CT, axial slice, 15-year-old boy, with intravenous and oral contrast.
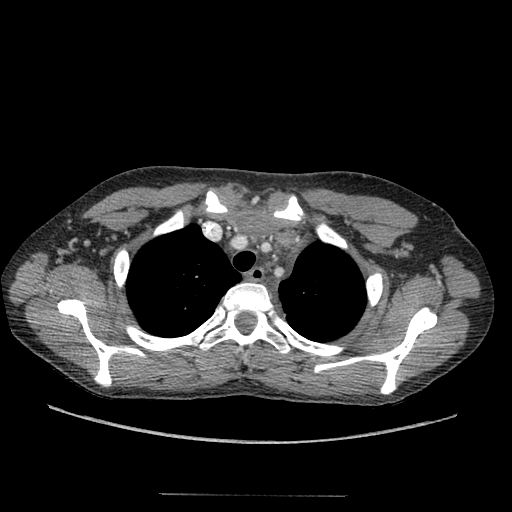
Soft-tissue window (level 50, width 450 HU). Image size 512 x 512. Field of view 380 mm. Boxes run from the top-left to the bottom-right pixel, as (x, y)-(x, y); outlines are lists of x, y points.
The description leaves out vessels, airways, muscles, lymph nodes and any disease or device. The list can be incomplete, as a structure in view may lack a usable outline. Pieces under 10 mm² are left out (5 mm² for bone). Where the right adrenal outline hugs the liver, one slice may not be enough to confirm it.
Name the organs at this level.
Spinal canal, right lung, left lung and esophagus.
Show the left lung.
Outline (316, 241) (334, 246) (346, 254) (357, 267) (365, 290) (365, 304) (355, 324) (346, 333) (327, 341) (315, 341) (299, 333) (288, 322) (280, 298) (280, 284) (292, 274) (303, 251).
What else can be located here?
- Spinal canal: outline (246, 312) (252, 314) (255, 317) (256, 322) (255, 326) (250, 331) (243, 332) (238, 329) (236, 320) (239, 315)
- Right lung: outline (191, 224) (198, 226) (202, 236) (221, 249) (240, 279) (225, 291) (213, 312) (194, 329) (172, 337) (156, 335) (140, 324) (128, 300) (126, 283) (130, 268) (136, 255) (149, 242)
- Esophagus: outline (254, 268) (262, 269) (264, 273) (263, 279) (253, 282) (247, 280) (244, 274)
- Bones: outline (68, 299) (76, 299) (84, 302) (83, 305) (86, 310) (88, 327) (96, 339) (107, 346) (118, 348) (131, 347) (139, 350) (144, 354) (140, 356) (137, 354) (130, 354) (125, 351) (113, 353) (108, 359) (108, 371) (111, 378) (111, 382) (108, 385) (100, 383) (95, 379) (99, 370) (99, 358) (95, 348) (87, 338) (81, 322) (71, 314) (61, 313) (57, 307) (57, 305) (62, 300); outline (122, 250) (127, 252) (129, 264) (125, 279) (120, 286) (118, 285) (114, 275) (114, 264) (117, 255); outline (220, 307) (224, 311) (224, 316) (216, 325) (207, 330) (196, 344) (183, 344) (167, 350) (151, 350) (136, 343) (127, 332) (127, 328) (130, 326) (150, 336) (168, 339) (179, 338) (186, 336) (197, 329) (211, 318) (216, 310); outline (180, 211) (183, 216) (183, 225) (181, 227) (166, 232) (157, 234) (154, 233) (160, 225) (168, 221); outline (250, 283) (259, 284) (265, 288) (272, 306) (263, 312) (266, 321) (285, 339) (287, 336) (274, 322) (276, 317) (307, 340) (337, 346) (341, 350) (330, 356) (321, 356) (288, 343) (289, 351) (282, 354) (277, 352) (278, 350) (273, 344) (261, 338) (242, 345) (233, 339) (227, 339) (206, 349) (201, 348) (200, 344) (206, 336) (225, 323) (229, 310) (223, 303) (228, 291) (240, 284) with a hole (242, 309) (252, 310) (258, 317) (254, 330) (248, 336) (242, 335) (234, 325) (234, 316); outline (209, 191) (212, 191) (217, 196) (218, 201) (227, 209) (227, 211) (207, 211) (207, 204) (205, 201) (207, 193); (269, 311)-(273, 315); outline (292, 196) (295, 197) (298, 205) (302, 210) (300, 218) (298, 220) (290, 220) (276, 217) (274, 213) (276, 211) (281, 211) (285, 209) (288, 205) (288, 200); outline (422, 308) (427, 308) (436, 316) (436, 323) (416, 336) (411, 349) (399, 363) (395, 376) (395, 388) (390, 392) (383, 393) (381, 391) (387, 376) (387, 367) (384, 362) (362, 359) (350, 364) (322, 369) (317, 372) (314, 370) (315, 367) (320, 364) (340, 362) (354, 357) (382, 354) (392, 350) (404, 340) (410, 320); outline (322, 224) (324, 224) (342, 238) (345, 241) (346, 247) (342, 247) (324, 241) (319, 236) (317, 231) (317, 229); outline (376, 273) (378, 273) (381, 276) (382, 290) (379, 299) (374, 305) (372, 305) (368, 297) (366, 282) (370, 276)
- Skin surface: outline (150, 166) (228, 168) (286, 174) (346, 171) (398, 184) (443, 209) (479, 252) (493, 291) (489, 327) (478, 346) (464, 360) (425, 389) (397, 403) (377, 407) (295, 403) (253, 395) (164, 401) (113, 399) (91, 393) (50, 367) (15, 336) (2, 297) (1, 274) (22, 243) (75, 200) (117, 174)